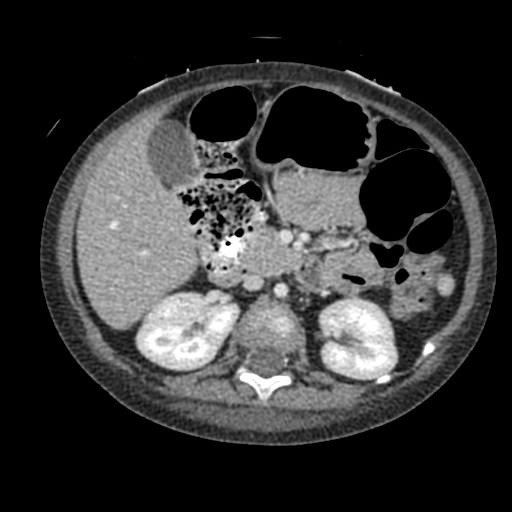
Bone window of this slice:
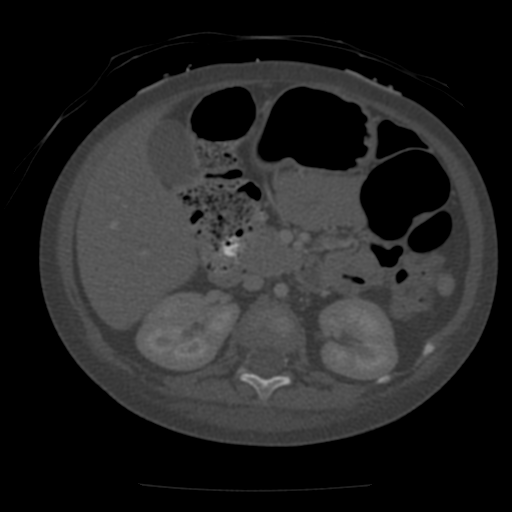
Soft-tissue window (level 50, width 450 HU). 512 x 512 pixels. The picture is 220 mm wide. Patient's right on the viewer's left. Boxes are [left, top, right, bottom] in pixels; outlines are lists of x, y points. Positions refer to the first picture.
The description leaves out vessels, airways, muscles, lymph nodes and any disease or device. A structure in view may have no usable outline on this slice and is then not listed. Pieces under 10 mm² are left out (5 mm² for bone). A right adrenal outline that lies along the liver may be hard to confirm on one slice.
Axial CT, female under 2 years old, IV contrast given.
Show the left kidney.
Outline 350,299 378,305 391,322 398,362 378,377 356,379 333,371 322,363 320,348 328,340 348,348 357,348 366,343 366,339 359,333 347,329 326,331 318,325 318,316 323,309 334,302; 8.7 cm².
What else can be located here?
- Spinal canal: [250, 349, 283, 375]
- Liver: outline 155,113 158,115 143,141 145,164 195,244 197,261 187,279 152,300 131,324 116,328 97,313 82,283 76,243 78,213 88,180 106,152 134,124; 28.7 cm²
- Gallbladder: outline 165,119 179,122 191,142 198,165 197,176 192,181 169,185 158,180 148,165 145,151 146,138 150,129 157,122; 5.0 cm²
- Spleen: [438, 272, 454, 294]
- Stomach: outline 300,82 350,95 367,107 372,119 371,152 361,169 339,174 291,165 268,169 255,163 250,153 268,106 282,89; 16.4 cm²
- Pancreas: [249, 227, 302, 274]; 2.9 cm²
- Duodenum: outline 248,243 251,243 251,253 247,271 241,280 235,285 231,286 219,286 212,283 208,278 210,273 215,269 222,273 231,270 237,264 244,248; [293, 254, 324, 292]; 3.2 cm²
- Small intestine: outline 284,171 341,177 358,175 354,198 363,222 356,225 323,226 315,230 308,230 291,222 282,212 278,192 278,175; [324, 245, 384, 294]; 11.4 cm²
- Large intestine: outline 238,83 254,92 259,115 235,150 245,163 244,177 255,180 264,191 260,209 266,210 268,217 264,232 245,242 230,268 222,270 215,266 206,269 199,261 198,244 188,232 174,202 173,189 196,182 201,171 195,138 186,123 191,107 207,91; outline 381,115 414,127 437,153 452,178 452,196 447,206 453,214 454,231 446,245 428,255 444,258 441,268 435,273 433,308 402,319 390,315 392,272 380,268 368,250 364,231 366,220 357,199 358,186 372,160 374,127; 45.4 cm²
- Right kidney: outline 179,292 198,292 211,304 181,330 178,338 182,342 196,338 225,304 235,303 239,307 239,314 218,351 204,365 192,370 163,366 143,355 135,344 136,332 146,312 159,301; 9.7 cm²
- Bones: outline 242,368 248,373 253,373 264,379 268,379 274,376 288,376 290,382 288,384 276,387 266,397 262,398 252,385 240,379 239,370; [249, 310, 293, 337]
- Skin surface: outline 262,60 297,62 353,72 395,90 426,110 456,138 473,162 485,187 495,227 497,261 491,306 476,343 461,365 433,394 400,417 361,433 322,442 252,445 215,441 170,429 133,412 99,386 74,359 53,323 41,282 40,240 46,207 60,174 84,139 118,107 159,80 197,68